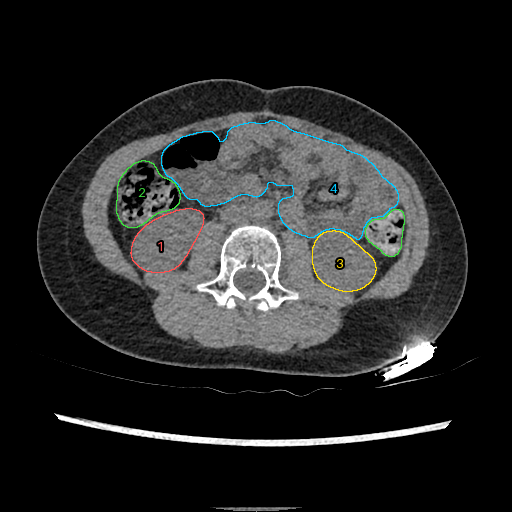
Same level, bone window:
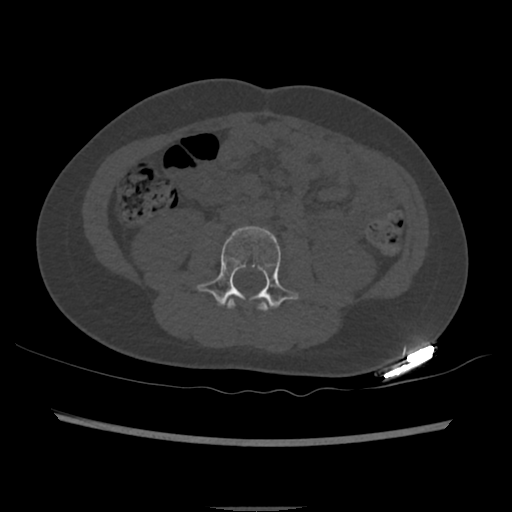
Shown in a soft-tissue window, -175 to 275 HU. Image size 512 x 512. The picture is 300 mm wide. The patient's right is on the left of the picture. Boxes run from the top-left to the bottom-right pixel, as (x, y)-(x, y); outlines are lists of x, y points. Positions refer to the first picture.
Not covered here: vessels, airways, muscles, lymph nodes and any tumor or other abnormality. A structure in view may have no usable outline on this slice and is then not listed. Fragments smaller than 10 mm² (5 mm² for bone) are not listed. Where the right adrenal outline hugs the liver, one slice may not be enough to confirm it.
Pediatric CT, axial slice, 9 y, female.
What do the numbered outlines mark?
1: right kidney
2: large intestine
3: left kidney
4: small intestine
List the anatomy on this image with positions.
Small intestine: outline (269, 120) (340, 144) (362, 155) (395, 187) (397, 204) (383, 216) (372, 217) (359, 239) (333, 228) (307, 237) (289, 229) (278, 213) (279, 201) (293, 194) (291, 185) (269, 182) (259, 196) (241, 194) (224, 203) (204, 206) (196, 199) (187, 198) (162, 168) (163, 150) (182, 136) (212, 131) (222, 141) (233, 126)
Large intestine: outline (141, 160) (153, 163) (163, 177) (174, 182) (179, 190) (180, 199) (174, 208) (157, 213) (137, 227) (127, 227) (121, 223) (116, 213) (117, 185) (126, 169); outline (393, 209) (399, 209) (403, 212) (404, 224) (401, 238) (401, 247) (397, 254) (394, 256) (388, 256) (382, 253) (378, 248) (368, 241) (365, 236) (365, 228) (371, 220) (383, 218)
Right kidney: outline (185, 208) (199, 210) (204, 218) (195, 241) (181, 263) (174, 269) (164, 272) (151, 272) (139, 267) (132, 260) (130, 253) (132, 242) (137, 233) (152, 220)
Left kidney: outline (332, 230) (346, 234) (373, 258) (376, 267) (375, 274) (364, 287) (352, 291) (342, 291) (326, 285) (317, 277) (312, 264) (312, 247) (320, 234)
Bones: outline (245, 226) (266, 229) (275, 237) (280, 251) (279, 284) (295, 292) (296, 299) (285, 299) (276, 307) (269, 306) (266, 310) (258, 308) (258, 305) (266, 300) (250, 298) (265, 286) (266, 278) (253, 263) (240, 267) (233, 275) (234, 286) (245, 298) (231, 295) (235, 304) (232, 307) (229, 308) (225, 304) (219, 305) (212, 294) (197, 288) (199, 284) (212, 281) (219, 275) (220, 256) (225, 241) (234, 230)
Skin surface: outline (212, 79) (238, 80) (267, 88) (313, 86) (338, 92) (385, 116) (421, 150) (453, 201) (467, 250) (467, 273) (461, 299) (436, 342) (428, 341) (413, 349) (404, 349) (401, 356) (390, 363) (381, 362) (369, 372) (343, 377) (286, 375) (251, 369) (202, 369) (147, 361) (117, 351) (87, 334) (59, 308) (46, 287) (37, 253) (40, 214) (59, 175) (101, 130) (134, 105) (171, 88)